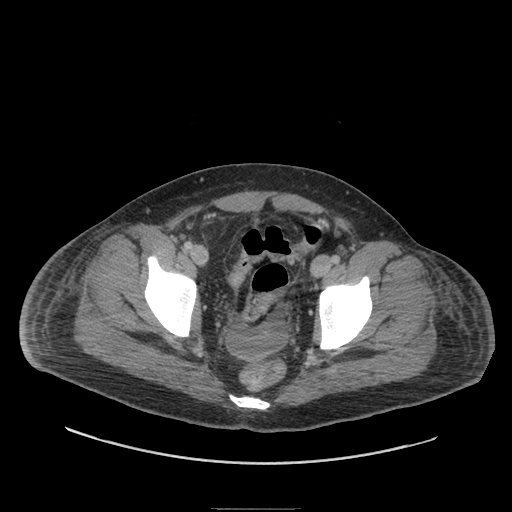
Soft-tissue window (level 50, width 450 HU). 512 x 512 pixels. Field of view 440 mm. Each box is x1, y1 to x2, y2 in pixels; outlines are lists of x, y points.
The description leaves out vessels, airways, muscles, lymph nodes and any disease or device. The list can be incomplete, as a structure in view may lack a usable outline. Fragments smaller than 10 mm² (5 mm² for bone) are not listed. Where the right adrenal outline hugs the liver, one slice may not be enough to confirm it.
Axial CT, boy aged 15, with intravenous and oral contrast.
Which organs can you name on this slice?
Large intestine and rectum.
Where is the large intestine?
Outline [304, 223, 318, 223, 322, 226, 321, 242, 300, 261, 292, 265, 282, 262, 290, 276, 286, 292, 256, 320, 244, 320, 242, 310, 250, 288, 251, 274, 258, 266, 269, 262, 270, 258, 267, 256, 254, 264, 234, 291, 225, 278, 240, 255, 240, 235, 249, 228, 276, 224, 291, 242, 297, 243, 302, 240]; 36.2 cm².
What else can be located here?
- Rectum: x1=240 y1=360 x2=285 y2=390; 7.7 cm²
- Bones: outline [150, 256, 154, 256, 160, 267, 165, 271, 182, 274, 195, 283, 196, 296, 190, 318, 190, 328, 186, 336, 178, 336, 166, 329, 159, 322, 146, 301, 144, 291, 148, 278, 147, 262]; outline [231, 395, 236, 398, 249, 397, 258, 399, 268, 403, 269, 405, 263, 409, 239, 406, 230, 398]; outline [365, 276, 369, 280, 372, 302, 368, 320, 357, 335, 347, 343, 338, 348, 321, 348, 320, 294, 328, 286, 354, 285]
- Skin surface: outline [249, 162, 310, 168, 343, 180, 386, 210, 414, 240, 463, 267, 482, 288, 493, 320, 495, 341, 480, 377, 467, 387, 426, 403, 303, 431, 262, 433, 247, 429, 216, 429, 147, 413, 41, 371, 28, 362, 18, 336, 20, 311, 36, 274, 59, 248, 125, 204, 162, 184, 205, 168]